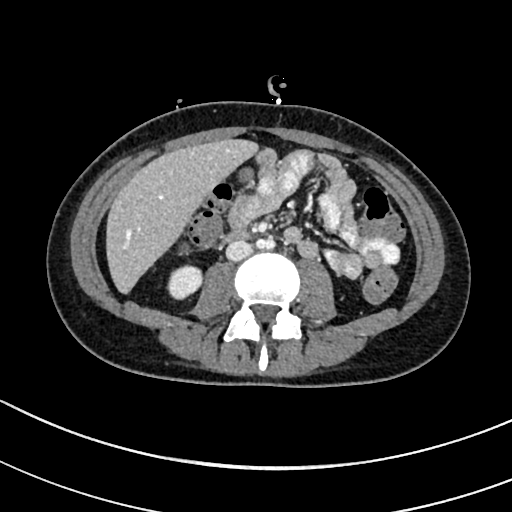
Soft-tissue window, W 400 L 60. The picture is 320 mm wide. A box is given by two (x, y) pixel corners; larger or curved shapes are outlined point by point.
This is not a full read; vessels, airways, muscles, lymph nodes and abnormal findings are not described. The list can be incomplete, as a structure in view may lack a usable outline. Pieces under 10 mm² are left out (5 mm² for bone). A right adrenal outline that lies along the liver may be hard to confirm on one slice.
CT, axial slice, 16 y, female, with contrast.
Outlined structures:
[{"structure": "liver", "location": ["outline (227, 139) (249, 140) (259, 147) (208, 191) (180, 234) (131, 288) (121, 293) (111, 276) (106, 253) (108, 215) (118, 193) (138, 171) (163, 154)"]},
{"structure": "right kidney", "location": ["(167, 264)-(202, 300)"]},
{"structure": "large intestine", "location": ["outline (223, 180) (233, 184) (234, 196) (227, 210) (221, 215) (223, 231) (219, 241) (206, 249) (177, 255) (177, 249) (196, 209) (211, 190)", "(358, 185)-(407, 243)", "(361, 265)-(399, 305)"]},
{"structure": "duodenum", "location": ["outline (235, 230) (247, 232) (250, 235) (249, 239) (236, 239) (222, 245) (222, 240) (229, 233)"]},
{"structure": "small intestine", "location": ["outline (267, 146) (275, 150) (279, 160) (298, 148) (337, 158) (356, 185) (352, 207) (358, 235) (380, 237) (397, 245) (399, 261) (396, 264) (380, 263) (371, 268) (364, 266) (354, 280) (344, 275) (338, 277) (333, 272) (322, 253) (323, 248) (358, 252) (341, 237) (328, 234) (324, 229) (316, 199) (330, 184) (317, 168) (303, 176) (299, 187) (284, 198) (277, 209) (255, 218) (247, 230) (229, 231) (226, 219) (230, 207) (238, 195) (255, 192) (258, 171) (254, 157)", "outline (288, 226) (298, 227) (302, 233) (302, 238) (304, 240) (314, 240) (317, 242) (319, 247) (317, 258) (306, 259) (298, 254) (296, 245) (292, 242) (287, 241) (282, 236) (283, 230)"]},
{"structure": "gallbladder", "location": ["(237, 167)-(253, 181)"]},
{"structure": "bones", "location": ["outline (261, 253) (282, 255) (297, 270) (299, 289) (289, 303) (288, 311) (300, 321) (300, 337) (274, 338) (272, 327) (276, 323) (277, 313) (282, 308) (271, 303) (253, 303) (248, 307) (259, 326) (259, 338) (257, 340) (234, 338) (227, 342) (224, 336) (230, 322) (244, 303) (235, 287) (237, 273) (247, 261)", "(259, 345)-(267, 370)"]},
{"structure": "skin surface", "location": ["outline (222, 100) (318, 108) (352, 120) (396, 148) (439, 191) (463, 232) (469, 253) (471, 283) (467, 306) (455, 334) (432, 359) (404, 375) (361, 385) (204, 385) (149, 377) (115, 367) (91, 353) (70, 332) (58, 314) (46, 274) (50, 229) (66, 193) (109, 146) (133, 128) (180, 106)"]}]